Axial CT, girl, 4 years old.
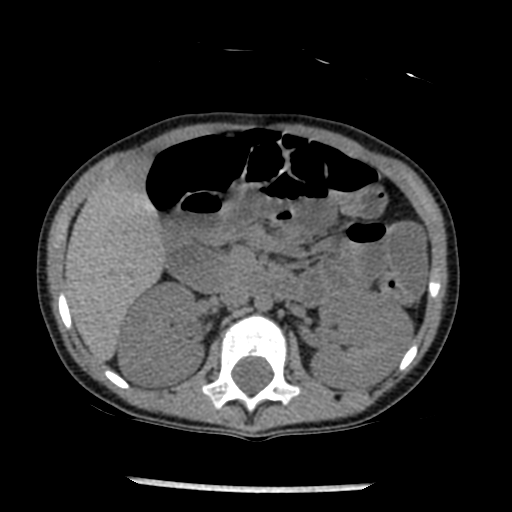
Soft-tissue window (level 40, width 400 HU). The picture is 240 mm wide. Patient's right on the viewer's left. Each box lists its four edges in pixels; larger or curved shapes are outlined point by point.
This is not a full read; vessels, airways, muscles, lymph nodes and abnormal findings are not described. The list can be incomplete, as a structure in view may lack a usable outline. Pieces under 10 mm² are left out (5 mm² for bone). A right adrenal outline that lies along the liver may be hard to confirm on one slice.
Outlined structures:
Spinal canal: left=232, top=355, right=273, bottom=393
Liver: outline (139, 152) (151, 155) (143, 175) (142, 190) (156, 214) (163, 260) (156, 277) (123, 312) (111, 356) (100, 361) (84, 341) (68, 304) (65, 289) (68, 247) (80, 212) (96, 185) (116, 164)
Pancreas: left=231, top=245, right=257, bottom=267
Duodenum: outline (183, 241) (192, 241) (225, 255) (246, 269) (265, 270) (291, 276) (293, 288) (290, 297) (240, 289) (209, 294) (197, 291) (170, 273) (165, 266) (168, 253)
Small intestine: outline (274, 145) (284, 151) (312, 148) (323, 162) (329, 183) (340, 193) (350, 194) (380, 184) (389, 197) (382, 216) (385, 223) (413, 219) (424, 227) (428, 238) (428, 277) (419, 298) (411, 297) (398, 281) (395, 271) (388, 267) (368, 287) (334, 295) (309, 307) (294, 298) (295, 279) (321, 255) (287, 258) (241, 242) (211, 246) (198, 240) (179, 205) (198, 192) (227, 193) (243, 178) (253, 147)
Large intestine: outline (212, 133) (236, 136) (246, 141) (249, 147) (247, 163) (240, 177) (227, 190) (195, 191) (171, 210) (181, 216) (191, 236) (166, 248) (160, 232) (160, 216) (169, 212) (154, 206) (146, 195) (148, 167) (160, 150) (188, 138); outline (253, 126) (280, 128) (327, 143) (371, 166) (379, 174) (379, 179) (361, 189) (349, 192) (340, 191) (331, 183) (324, 159) (313, 146) (304, 149) (299, 147) (286, 149) (278, 143) (255, 144) (238, 133) (240, 129); outline (388, 270) (393, 272) (400, 288) (412, 300) (412, 303) (410, 305) (401, 304) (386, 294) (380, 288) (378, 281) (380, 277)
Right kidney: outline (161, 281) (172, 281) (193, 291) (196, 324) (205, 343) (205, 353) (199, 367) (187, 378) (164, 387) (145, 387) (131, 382) (120, 371) (118, 337) (131, 305)
Left kidney: outline (359, 290) (377, 292) (400, 306) (413, 324) (413, 337) (395, 367) (382, 380) (367, 387) (337, 389) (321, 382) (310, 371) (310, 363) (322, 336) (320, 308) (328, 300)
Skeleton: left=59, top=295, right=70, bottom=326; left=106, top=371, right=127, bottom=387; outline (258, 316) (278, 328) (285, 348) (283, 380) (299, 391) (285, 403) (281, 399) (263, 398) (250, 409) (243, 399) (233, 398) (217, 407) (204, 392) (203, 387) (212, 384) (219, 377) (226, 333) (241, 321) with a hole (245, 355) (263, 356) (274, 371) (271, 382) (252, 399) (245, 396) (230, 375) (234, 364); left=400, top=347, right=416, bottom=369; left=430, top=283, right=439, bottom=295
Outer skin contour: outline (202, 112) (303, 114) (347, 124) (408, 156) (441, 193) (453, 221) (459, 256) (459, 293) (453, 322) (437, 358) (423, 378) (374, 419) (341, 431) (269, 439) (242, 439) (164, 427) (125, 415) (95, 397) (70, 374) (58, 355) (42, 316) (36, 287) (38, 240) (52, 200) (87, 160) (107, 146) (162, 120)